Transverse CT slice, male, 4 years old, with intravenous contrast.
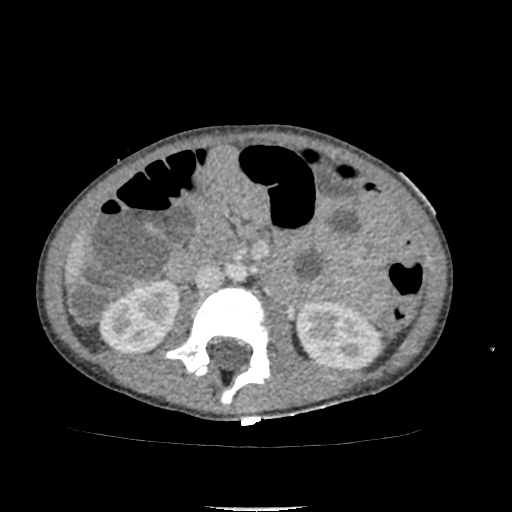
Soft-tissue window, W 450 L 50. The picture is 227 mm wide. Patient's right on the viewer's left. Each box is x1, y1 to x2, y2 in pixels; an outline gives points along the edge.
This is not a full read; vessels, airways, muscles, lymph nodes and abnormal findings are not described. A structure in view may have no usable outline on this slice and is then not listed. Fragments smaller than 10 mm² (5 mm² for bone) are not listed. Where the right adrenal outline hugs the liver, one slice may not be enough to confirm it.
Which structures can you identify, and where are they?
Liver at outline [82, 228, 84, 229, 85, 234, 85, 251, 83, 261, 74, 278, 68, 284, 66, 284, 65, 271, 68, 256, 74, 238, 79, 230]. Large intestine: outline [194, 146, 207, 148, 208, 154, 199, 172, 197, 193, 191, 201, 193, 226, 165, 274, 121, 294, 101, 312, 93, 325, 75, 319, 68, 306, 67, 292, 86, 258, 87, 225, 93, 211, 140, 166, 170, 152]; x1=297 y1=146 x2=323 y2=166; x1=331 y1=162 x2=359 y2=181; x1=381 y1=259 x2=424 y2=334. Right kidney at outline [157, 281, 168, 281, 173, 284, 179, 297, 176, 314, 167, 333, 156, 345, 142, 352, 125, 352, 109, 345, 100, 330, 105, 310, 123, 295]. Small intestine at outline [246, 142, 288, 146, 313, 167, 330, 163, 330, 171, 345, 182, 369, 177, 392, 193, 417, 236, 422, 254, 419, 258, 396, 258, 387, 266, 385, 277, 392, 300, 378, 326, 355, 310, 333, 301, 314, 300, 296, 306, 281, 305, 269, 297, 258, 269, 274, 264, 293, 249, 294, 232, 283, 220, 259, 221, 239, 229, 225, 244, 226, 265, 202, 267, 191, 282, 181, 283, 167, 276, 174, 258, 194, 230, 194, 201, 210, 149, 217, 145]. The left kidney is at outline [315, 302, 337, 304, 365, 319, 377, 332, 381, 341, 377, 355, 368, 364, 351, 369, 325, 365, 309, 355, 300, 340, 297, 321, 301, 309]. Bones at outline [225, 288, 243, 289, 259, 302, 263, 312, 261, 324, 267, 333, 265, 351, 269, 364, 269, 374, 262, 382, 243, 385, 227, 403, 222, 400, 223, 394, 250, 365, 253, 349, 247, 342, 226, 335, 212, 337, 205, 347, 208, 362, 206, 371, 201, 375, 188, 370, 181, 360, 167, 355, 187, 341, 196, 313, 203, 302]. Skin surface: outline [220, 125, 292, 126, 331, 136, 391, 166, 407, 177, 428, 200, 449, 250, 451, 298, 445, 323, 434, 346, 402, 379, 371, 395, 322, 409, 238, 423, 195, 417, 134, 399, 89, 378, 55, 348, 40, 318, 36, 282, 42, 250, 61, 214, 82, 190, 124, 159, 173, 136].